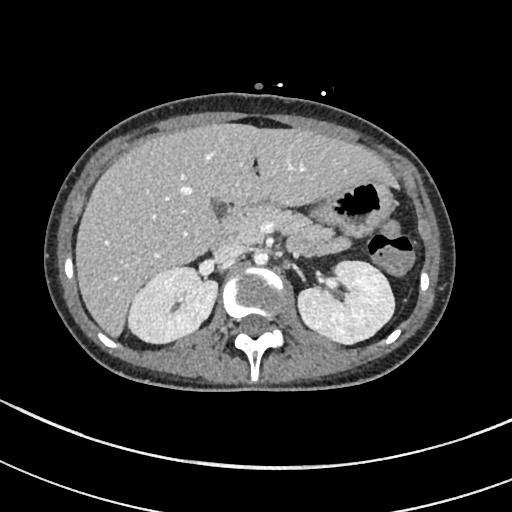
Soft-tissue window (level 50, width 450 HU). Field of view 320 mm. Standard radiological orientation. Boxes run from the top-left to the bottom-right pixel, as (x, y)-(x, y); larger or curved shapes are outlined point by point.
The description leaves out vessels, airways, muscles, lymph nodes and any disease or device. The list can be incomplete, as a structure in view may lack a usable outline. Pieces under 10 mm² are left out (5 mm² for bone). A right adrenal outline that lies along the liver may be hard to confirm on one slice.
Pediatric CT, axial slice, girl, 16 years old, with contrast.
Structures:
[{"structure": "spinal canal", "location": ["(241, 314)-(266, 335)"]},
{"structure": "liver", "location": ["outline (220, 123) (299, 129) (355, 144) (379, 158) (399, 187) (378, 179) (361, 179) (303, 205) (279, 204) (270, 196) (241, 202) (213, 197) (208, 203) (208, 210) (218, 223) (218, 229) (208, 248) (187, 263) (165, 267) (147, 278) (129, 302) (121, 332) (116, 338) (110, 336) (88, 310) (76, 271) (78, 233) (94, 187) (116, 160) (136, 146) (174, 132)"]},
{"structure": "gallbladder", "location": ["(210, 199)-(229, 221)"]},
{"structure": "stomach", "location": ["outline (361, 181) (374, 181) (383, 184) (391, 192) (395, 203) (388, 217) (369, 234) (361, 238) (354, 238) (316, 221) (308, 215) (316, 204)"]},
{"structure": "pancreas", "location": ["outline (273, 209) (294, 210) (317, 224) (332, 229) (334, 234) (329, 239) (322, 241) (300, 239) (281, 233) (275, 229) (272, 221) (264, 219) (259, 225) (259, 231) (263, 232) (265, 235) (262, 242) (249, 244) (242, 241) (240, 238) (240, 228) (243, 221) (252, 214) (263, 213)"]},
{"structure": "duodenum", "location": ["outline (260, 198) (270, 198) (275, 203) (275, 207) (265, 211) (253, 212) (247, 215) (241, 221) (239, 226) (238, 242) (234, 244) (224, 245) (211, 251) (210, 248) (212, 243) (233, 212) (245, 202)"]},
{"structure": "small intestine", "location": ["(286, 235)-(351, 256)"]},
{"structure": "large intestine", "location": ["(364, 218)-(415, 277)"]},
{"structure": "right kidney", "location": ["outline (181, 266) (193, 268) (202, 281) (212, 280) (217, 283) (213, 307) (193, 333) (166, 343) (146, 342) (128, 326) (128, 311) (132, 300) (154, 275) (168, 268)"]},
{"structure": "left kidney", "location": ["outline (343, 260) (365, 262) (373, 266) (387, 280) (394, 300) (394, 309) (389, 319) (371, 336) (351, 344) (340, 343) (308, 327) (297, 304) (300, 292) (314, 286) (323, 288) (341, 302) (346, 287) (333, 270)"]},
{"structure": "skeleton", "location": ["(65, 259)-(72, 277)", "(98, 333)-(116, 347)", "outline (229, 283) (232, 285) (235, 284) (237, 289) (235, 294) (235, 300) (237, 304) (244, 307) (255, 307) (264, 311) (267, 314) (262, 315) (258, 313) (249, 313) (240, 318) (235, 318) (230, 315) (226, 311) (223, 302) (223, 291)", "outline (274, 330) (278, 330) (280, 332) (282, 336) (282, 342) (280, 345) (275, 347) (267, 347) (263, 351) (259, 361) (257, 379) (253, 380) (251, 376) (251, 366) (248, 356) (242, 349) (237, 348) (235, 346) (235, 339) (239, 334) (244, 333) (253, 340) (256, 340) (262, 334) (266, 332) (272, 333)", "outline (253, 267) (264, 268) (273, 272) (282, 285) (282, 287) (278, 289) (269, 284) (262, 276) (256, 273) (246, 272) (248, 268)", "(385, 330)-(400, 343)", "(421, 273)-(428, 290)"]},
{"structure": "outer skin contour", "location": ["outline (218, 92) (292, 96) (326, 102) (390, 134) (415, 155) (433, 179) (453, 232) (453, 284) (443, 314) (433, 330) (391, 371) (364, 383) (314, 391) (171, 389) (134, 381) (107, 369) (64, 324) (46, 283) (44, 240) (54, 201) (68, 173) (107, 130) (126, 118) (166, 102)"]}]